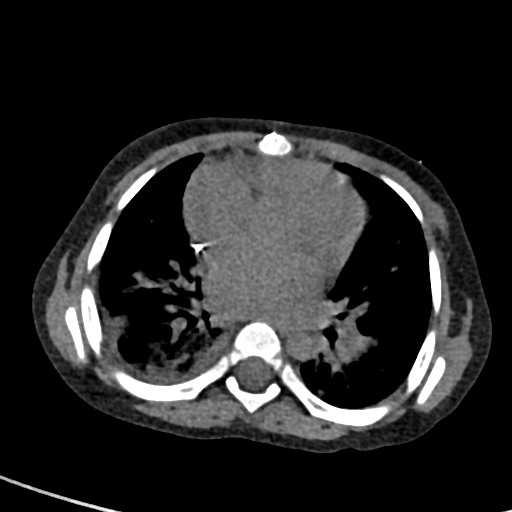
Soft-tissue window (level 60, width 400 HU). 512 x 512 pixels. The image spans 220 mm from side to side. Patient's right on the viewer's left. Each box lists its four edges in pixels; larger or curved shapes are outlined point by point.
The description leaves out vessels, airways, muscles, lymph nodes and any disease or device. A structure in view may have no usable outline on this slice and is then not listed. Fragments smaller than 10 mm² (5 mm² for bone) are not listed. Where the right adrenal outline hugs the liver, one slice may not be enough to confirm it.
CT, axial slice, girl, 3 years old.
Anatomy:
[{"structure": "right lung", "location": ["outline (194, 155) (200, 159) (183, 186) (179, 211) (192, 262) (186, 262) (184, 269) (176, 257) (169, 257) (165, 265) (170, 272) (166, 274) (150, 272) (134, 260) (132, 271) (116, 285) (120, 297) (134, 296) (144, 290) (157, 292) (169, 300) (158, 306) (169, 317) (150, 320) (162, 331) (144, 339) (139, 347) (139, 356) (133, 358) (125, 355) (121, 346) (132, 339) (132, 330) (137, 325) (124, 311) (112, 313) (100, 292) (106, 249) (114, 227) (132, 199) (165, 168)"]},
{"structure": "heart", "location": ["outline (227, 155) (244, 155) (267, 161) (316, 160) (340, 171) (359, 198) (365, 213) (357, 239) (323, 307) (312, 320) (236, 320) (220, 313) (207, 300) (198, 257) (190, 240) (185, 196) (195, 172) (202, 165)"]},
{"structure": "spinal canal", "location": ["left=239, top=359, right=269, bottom=390"]},
{"structure": "esophagus", "location": ["left=277, top=320, right=293, bottom=338"]},
{"structure": "left lung", "location": ["left=302, top=365, right=315, bottom=386", "outline (351, 168) (389, 187) (413, 213) (427, 253) (430, 297) (423, 340) (405, 376) (391, 391) (360, 404) (352, 404) (337, 393) (331, 393) (319, 377) (320, 367) (325, 365) (329, 370) (329, 384) (332, 386) (334, 378) (339, 376) (345, 383) (348, 397) (352, 383) (349, 371) (357, 364) (373, 360) (380, 347) (380, 334) (377, 331) (364, 332) (358, 324) (375, 300) (372, 297) (356, 298) (369, 290) (372, 283) (364, 283) (355, 293) (337, 298) (333, 295) (339, 284) (345, 284) (343, 272) (363, 247) (375, 217) (370, 202) (348, 171)"]},
{"structure": "bones", "location": ["left=65, top=307, right=84, bottom=358", "left=81, top=289, right=101, bottom=353", "left=88, top=224, right=110, bottom=269", "outline (223, 358) (226, 358) (227, 366) (221, 375) (208, 383) (194, 397) (189, 399) (167, 401) (145, 399) (126, 389) (116, 377) (117, 373) (122, 373) (137, 381) (152, 385) (170, 386) (182, 384) (215, 368)", "outline (150, 170) (154, 170) (153, 174) (134, 195) (121, 208) (119, 208) (118, 204) (126, 191) (135, 181)", "outline (230, 377) (234, 378) (238, 388) (241, 391) (249, 394) (263, 394) (272, 384) (275, 384) (279, 388) (279, 391) (272, 398) (263, 402) (254, 410) (250, 411) (228, 388) (226, 381)", "outline (258, 322) (267, 325) (277, 338) (279, 343) (279, 350) (272, 357) (274, 360) (280, 361) (280, 364) (277, 368) (272, 363) (259, 355) (248, 355) (241, 357) (234, 363) (231, 360) (231, 355) (233, 352) (240, 352) (235, 345) (238, 335) (245, 327)", "left=259, top=132, right=289, bottom=154", "outline (286, 366) (290, 368) (294, 376) (310, 393) (331, 406) (347, 410) (364, 410) (386, 407) (387, 411) (372, 423) (359, 426) (341, 424) (315, 416) (284, 381) (282, 373)", "outline (383, 177) (395, 182) (411, 196) (420, 209) (422, 217) (421, 219) (418, 218) (407, 202) (384, 180)", "outline (431, 332) (434, 333) (434, 347) (430, 361) (420, 382) (412, 390) (409, 391) (408, 379) (410, 372) (424, 341)", "left=418, top=357, right=444, bottom=403", "left=429, top=251, right=440, bottom=311"]},
{"structure": "skin surface", "location": ["outline (208, 116) (282, 120) (365, 134) (408, 154) (442, 184) (457, 209) (475, 257) (489, 309) (491, 340) (484, 365) (469, 391) (431, 429) (415, 439) (390, 447) (329, 453) (292, 450) (240, 439) (188, 438) (135, 425) (96, 409) (76, 394) (56, 371) (42, 347) (32, 312) (34, 283) (42, 263) (98, 175) (119, 151) (140, 136) (166, 124)"]}]